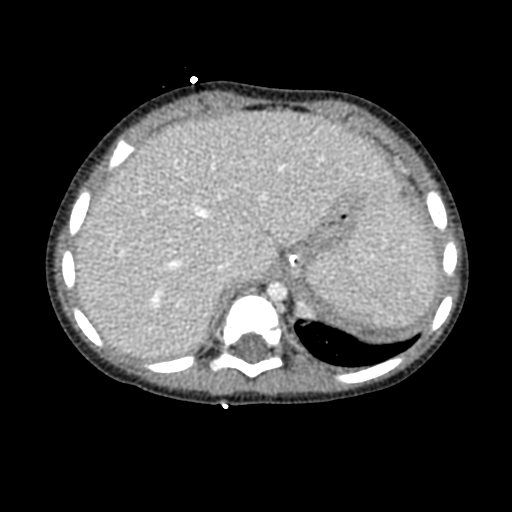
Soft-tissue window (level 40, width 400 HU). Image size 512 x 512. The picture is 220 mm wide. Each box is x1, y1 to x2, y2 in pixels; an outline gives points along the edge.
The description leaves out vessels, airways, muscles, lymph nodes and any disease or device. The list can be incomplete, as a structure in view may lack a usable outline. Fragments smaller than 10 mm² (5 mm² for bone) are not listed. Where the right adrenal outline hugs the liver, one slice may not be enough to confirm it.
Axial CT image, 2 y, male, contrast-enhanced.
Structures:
Spinal canal: x1=236 y1=333 x2=267 y2=362
Left lung: outline [311, 324, 321, 324, 332, 330, 336, 330, 365, 346, 391, 346, 404, 343, 407, 343, 407, 345, 400, 351, 372, 363, 339, 365, 315, 355, 300, 338, 296, 327, 305, 328]
Liver: outline [252, 110, 302, 112, 335, 120, 380, 148, 408, 190, 377, 189, 357, 199, 333, 205, 306, 237, 282, 250, 264, 273, 255, 279, 222, 288, 203, 337, 188, 352, 156, 359, 137, 359, 117, 352, 85, 312, 78, 285, 78, 244, 92, 201, 120, 165, 163, 126, 193, 118]
Spleen: outline [380, 191, 398, 192, 409, 200, 425, 224, 437, 256, 436, 289, 429, 308, 411, 325, 393, 329, 369, 326, 337, 313, 313, 292, 304, 277, 304, 268, 310, 259, 346, 238, 356, 226, 358, 206]
Stomach: outline [339, 205, 345, 205, 352, 212, 354, 218, 352, 229, 337, 243, 312, 256, 302, 266, 299, 273, 290, 271, 283, 260, 284, 253, 306, 240, 326, 215]
Bones: x1=62 y1=251 x2=75 y2=286; x1=70 y1=192 x2=89 y2=234; x1=74 y1=310 x2=101 y2=345; x1=110 y1=141 x2=133 y2=167; x1=148 y1=356 x2=193 y2=372; outline [224, 353, 243, 360, 248, 364, 255, 364, 263, 360, 268, 360, 275, 357, 279, 358, 281, 364, 277, 367, 261, 371, 254, 376, 250, 376, 235, 367, 221, 367, 215, 370, 213, 369, 212, 364, 214, 361, 217, 360]; x1=223 y1=295 x2=280 y2=345; outline [398, 358, 400, 359, 400, 361, 393, 368, 381, 375, 363, 381, 348, 383, 342, 381, 338, 377, 345, 374, 355, 373, 389, 360]; x1=427 y1=192 x2=446 y2=229; x1=432 y1=296 x2=451 y2=329; x1=443 y1=242 x2=456 y2=274
Skin surface: outline [198, 81, 233, 81, 352, 94, 391, 113, 426, 148, 441, 172, 459, 214, 467, 249, 468, 282, 461, 310, 448, 335, 405, 378, 376, 391, 330, 401, 211, 405, 165, 397, 116, 380, 88, 361, 69, 339, 52, 306, 45, 269, 48, 237, 61, 200, 85, 158, 117, 122, 148, 100]